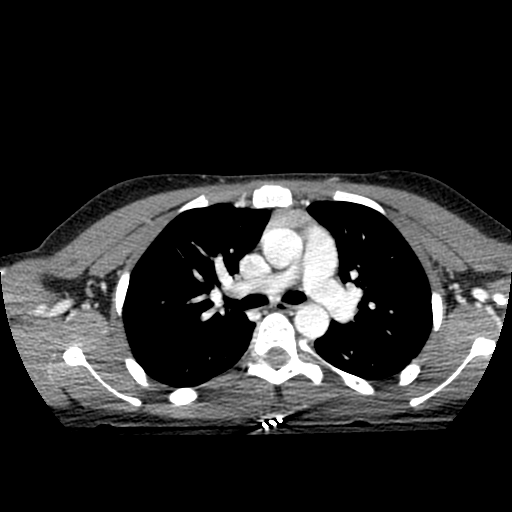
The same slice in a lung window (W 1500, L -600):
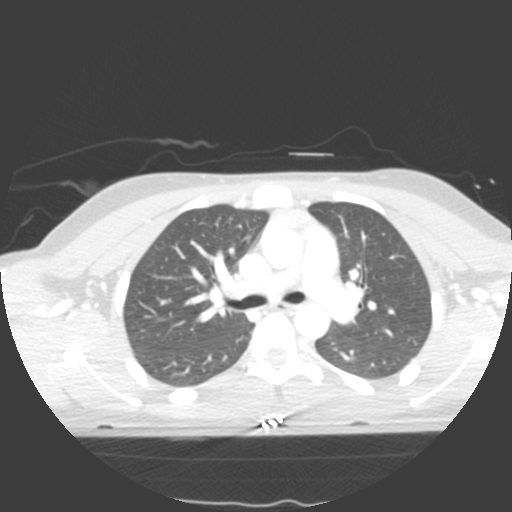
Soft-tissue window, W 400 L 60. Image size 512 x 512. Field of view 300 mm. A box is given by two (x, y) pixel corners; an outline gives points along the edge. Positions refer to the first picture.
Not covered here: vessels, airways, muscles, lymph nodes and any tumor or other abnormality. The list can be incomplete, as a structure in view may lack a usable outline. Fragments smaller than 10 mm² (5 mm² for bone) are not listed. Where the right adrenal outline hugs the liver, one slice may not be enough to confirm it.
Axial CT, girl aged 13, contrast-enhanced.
Outlined structures:
- Spinal canal: (266, 347)-(289, 367)
- Right lung: outline (217, 204) (228, 204) (241, 210) (264, 210) (269, 215) (233, 271) (226, 266) (220, 250) (211, 255) (193, 240) (190, 242) (213, 265) (212, 277) (215, 280) (208, 291) (187, 299) (185, 303) (197, 304) (208, 300) (210, 305) (197, 317) (199, 322) (206, 322) (217, 314) (223, 317) (226, 311) (230, 312) (233, 309) (227, 305) (228, 300) (241, 300) (256, 294) (266, 301) (240, 310) (253, 327) (247, 346) (231, 366) (194, 385) (172, 385) (148, 373) (130, 345) (124, 323) (124, 304) (130, 278) (140, 259) (175, 218) (188, 210) with a hole (192, 267) (204, 277) (205, 284) (192, 276)
- Left lung: outline (316, 202) (349, 202) (374, 210) (399, 233) (423, 271) (431, 308) (429, 332) (419, 350) (390, 375) (371, 378) (351, 373) (325, 359) (316, 349) (316, 341) (332, 323) (346, 326) (356, 322) (359, 305) (368, 287) (362, 285) (359, 271) (362, 266) (359, 263) (347, 271) (345, 280) (342, 278) (336, 237) (309, 211) with a hole (370, 299) (376, 303) (374, 310) (367, 307) with a hole (351, 349) (354, 351) (353, 359) (346, 361) (339, 353) (342, 351) (348, 355)
- Thymus: (266, 209)-(314, 230)
- Esophagus: (275, 302)-(297, 315)
- Skeleton: outline (74, 344) (80, 344) (78, 347) (81, 349) (85, 357) (85, 360) (104, 383) (120, 394) (138, 399) (140, 404) (136, 406) (127, 400) (117, 396) (103, 385) (85, 366) (68, 365) (63, 358) (63, 354) (70, 346); outline (125, 273) (128, 274) (128, 283) (121, 305) (121, 310) (118, 313) (115, 306) (115, 294) (120, 278); outline (129, 358) (132, 359) (143, 370) (145, 380) (147, 383) (146, 386) (143, 386) (138, 383) (129, 372) (125, 361); (169, 388)-(196, 405); (180, 195)-(207, 210); outline (274, 313) (280, 313) (292, 326) (298, 358) (305, 363) (315, 364) (319, 367) (322, 375) (318, 384) (314, 383) (303, 373) (298, 373) (278, 384) (248, 373) (249, 364) (258, 363) (260, 358) (274, 370) (278, 370) (285, 365) (290, 358) (287, 352) (279, 346) (272, 346) (262, 356) (253, 355) (255, 343) (253, 340) (256, 336) (254, 334) (258, 331) (259, 324) (268, 315); (253, 185)-(291, 207); (298, 340)-(312, 353); outline (331, 367) (364, 380) (373, 390) (372, 393) (364, 394) (350, 387) (346, 384) (344, 379); outline (337, 191) (355, 194) (368, 198) (375, 202) (383, 211) (382, 212) (363, 203) (344, 199) (335, 199) (334, 195); (400, 364)-(419, 385); outline (477, 337) (483, 337) (492, 340) (494, 342) (492, 351) (486, 357) (482, 355) (474, 356) (466, 363) (459, 373) (447, 384) (418, 404) (414, 406) (411, 405) (410, 402) (413, 398) (418, 398) (434, 390) (446, 381) (456, 371) (469, 354) (472, 344); (432, 293)-(442, 330)
- Outer skin contour: outline (376, 170) (412, 170) (432, 176) (468, 198) (510, 232) (511, 282) (504, 301) (501, 328) (495, 340) (495, 353) (451, 420) (414, 425) (363, 421) (340, 428) (70, 428) (46, 403) (28, 373) (10, 328) (0, 282) (1, 257) (35, 248) (93, 196) (113, 184) (137, 176) (172, 173) (369, 173)